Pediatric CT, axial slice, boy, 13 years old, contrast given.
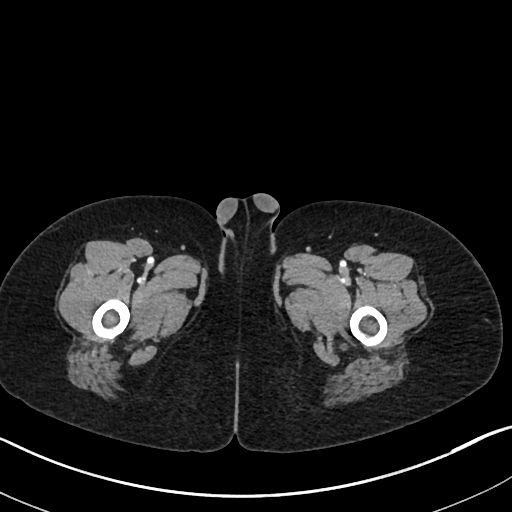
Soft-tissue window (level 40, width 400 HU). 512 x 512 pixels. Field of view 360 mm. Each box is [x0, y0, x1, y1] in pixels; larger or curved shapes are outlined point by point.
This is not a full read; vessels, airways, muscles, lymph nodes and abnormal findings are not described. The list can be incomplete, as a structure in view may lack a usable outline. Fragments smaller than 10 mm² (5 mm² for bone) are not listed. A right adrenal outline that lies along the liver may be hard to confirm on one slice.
Structures:
[{"structure": "gonads (testes)", "location": ["[216, 197, 237, 224]", "[253, 193, 278, 212]"]},
{"structure": "skeleton", "location": ["[92, 299, 129, 338]", "[350, 306, 387, 345]"]},
{"structure": "outer skin contour", "location": ["outline 254,194 271,197 283,212 327,200 383,204 419,214 450,232 478,262 499,305 503,341 497,366 490,378 457,405 399,431 342,447 293,454 256,451 234,442 213,451 182,453 129,445 46,417 0,386 1,278 22,251 48,226 78,208 121,196 171,196 211,210 224,197 240,198"]}]